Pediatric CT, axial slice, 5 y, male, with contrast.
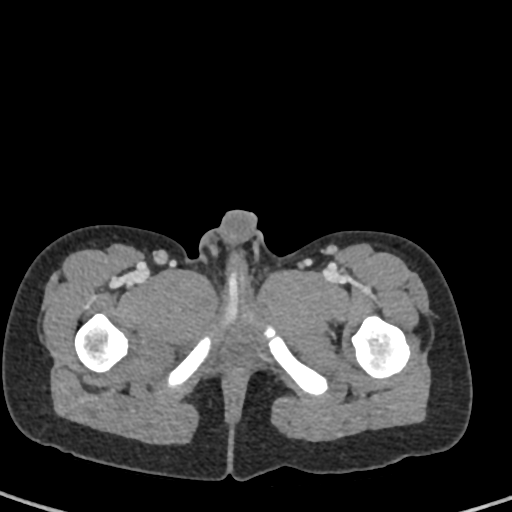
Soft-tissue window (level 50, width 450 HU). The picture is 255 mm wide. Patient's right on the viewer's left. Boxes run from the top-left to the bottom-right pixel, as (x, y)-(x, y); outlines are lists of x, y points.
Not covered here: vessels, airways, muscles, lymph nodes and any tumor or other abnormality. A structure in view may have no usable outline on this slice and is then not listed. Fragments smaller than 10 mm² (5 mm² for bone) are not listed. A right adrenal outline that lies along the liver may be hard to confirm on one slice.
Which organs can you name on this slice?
Rectum, gonad, upper right femur and upper left femur.
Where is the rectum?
At (233, 357)-(244, 370).
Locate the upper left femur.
Outline (371, 316) (379, 318) (400, 330) (407, 345) (407, 356) (401, 367) (397, 371) (383, 377) (371, 375) (364, 368) (356, 356) (352, 340) (352, 336) (359, 330) (365, 320).
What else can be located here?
Gonad: (205, 231)-(217, 245)
Upper right femur: outline (97, 314) (103, 315) (123, 335) (126, 343) (126, 352) (104, 371) (96, 371) (88, 367) (80, 359) (75, 347) (76, 334) (80, 328)
Remaining bones: outline (206, 337) (209, 339) (210, 343) (207, 354) (203, 360) (184, 381) (174, 386) (171, 386) (168, 382) (170, 374) (188, 356) (199, 342); outline (269, 327) (272, 328) (275, 332) (274, 336) (279, 337) (283, 341) (290, 353) (300, 363) (325, 379) (327, 388) (322, 393) (316, 395) (305, 391) (298, 385) (274, 357) (269, 346) (271, 338) (265, 334)
Body surface (skin): outline (236, 211) (251, 215) (267, 243) (279, 252) (295, 250) (331, 233) (364, 230) (400, 236) (430, 256) (455, 302) (471, 373) (469, 419) (462, 435) (452, 446) (439, 453) (370, 471) (318, 475) (280, 469) (250, 479) (197, 483) (93, 465) (38, 445) (22, 433) (1, 399) (1, 333) (20, 283) (35, 258) (61, 236) (94, 225) (141, 228) (191, 248) (225, 216)